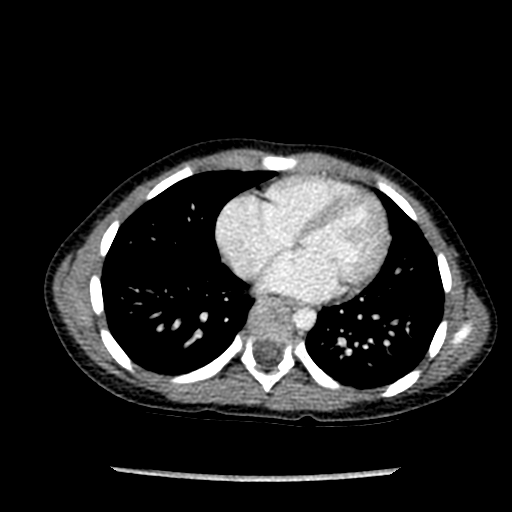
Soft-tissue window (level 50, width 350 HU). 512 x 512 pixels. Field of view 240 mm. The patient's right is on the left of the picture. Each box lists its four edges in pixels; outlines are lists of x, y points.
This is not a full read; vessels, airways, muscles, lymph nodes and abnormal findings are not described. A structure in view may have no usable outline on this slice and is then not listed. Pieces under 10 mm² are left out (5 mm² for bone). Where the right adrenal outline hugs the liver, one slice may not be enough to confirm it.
Pediatric CT, axial slice, 3-year-old female, with intravenous and oral contrast.
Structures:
Spinal canal: outline (265, 338) (273, 338) (276, 340) (280, 344) (285, 356) (282, 362) (270, 367) (260, 365) (253, 355) (254, 346) (260, 340)
Right lung: outline (225, 170) (273, 173) (268, 179) (227, 201) (214, 225) (213, 237) (220, 261) (244, 282) (244, 292) (252, 303) (243, 325) (229, 345) (210, 361) (182, 372) (148, 369) (126, 353) (108, 325) (101, 282) (106, 256) (120, 226) (147, 201) (190, 176) with a hole (197, 328) (203, 331) (202, 337) (186, 346) (186, 340)
Left lung: outline (381, 195) (389, 198) (416, 224) (431, 248) (443, 290) (442, 314) (427, 349) (414, 367) (392, 381) (357, 387) (338, 380) (319, 366) (308, 352) (306, 338) (324, 308) (339, 306) (355, 298) (362, 302) (364, 290) (379, 273) (392, 242) (390, 219) with a hole (389, 329) (395, 335) (386, 348) (382, 341) with a hole (338, 335) (343, 335) (350, 344) (355, 340) (363, 342) (368, 337) (374, 343) (366, 350) (356, 348) (351, 356) (340, 359) (334, 344)
Heart: outline (300, 173) (348, 180) (369, 189) (381, 202) (389, 225) (387, 251) (378, 267) (351, 289) (320, 301) (306, 301) (288, 293) (267, 291) (246, 282) (228, 266) (216, 238) (220, 213) (233, 198) (255, 187)
Esophagus: left=279, top=296, right=299, bottom=312
Skeleton: left=90, top=277, right=102, bottom=312; left=100, top=222, right=117, bottom=254; left=102, top=331, right=130, bottom=368; outline (187, 167) (191, 171) (189, 175) (172, 183) (154, 196) (148, 197) (148, 194) (156, 185) (166, 178); outline (237, 336) (241, 341) (241, 346) (239, 350) (217, 372) (203, 379) (197, 379) (190, 382) (178, 381) (178, 379) (181, 376) (202, 368) (219, 357) (234, 342); outline (248, 343) (251, 347) (252, 356) (255, 362) (253, 368) (257, 372) (266, 376) (274, 375) (280, 371) (278, 365) (283, 359) (285, 351) (288, 347) (290, 347) (291, 358) (293, 361) (292, 366) (275, 381) (267, 391) (264, 389) (263, 385) (250, 372) (242, 360); left=264, top=157, right=295, bottom=169; outline (302, 342) (305, 351) (311, 360) (336, 384) (335, 386) (325, 386) (315, 380) (302, 360) (295, 353) (296, 347); outline (381, 183) (389, 186) (409, 204) (414, 211) (415, 218) (408, 215) (390, 196) (380, 188); left=384, top=372, right=417, bottom=396; left=430, top=322, right=446, bottom=356; left=438, top=255, right=451, bottom=290
Outer skin contour: outline (222, 138) (346, 147) (389, 163) (422, 187) (457, 231) (495, 310) (495, 339) (472, 375) (454, 392) (434, 403) (399, 415) (361, 421) (284, 420) (163, 410) (121, 399) (89, 378) (62, 345) (46, 307) (45, 277) (54, 254) (76, 226) (127, 178) (181, 148)